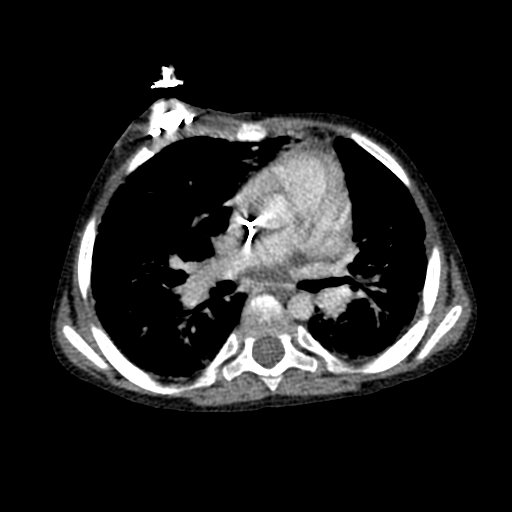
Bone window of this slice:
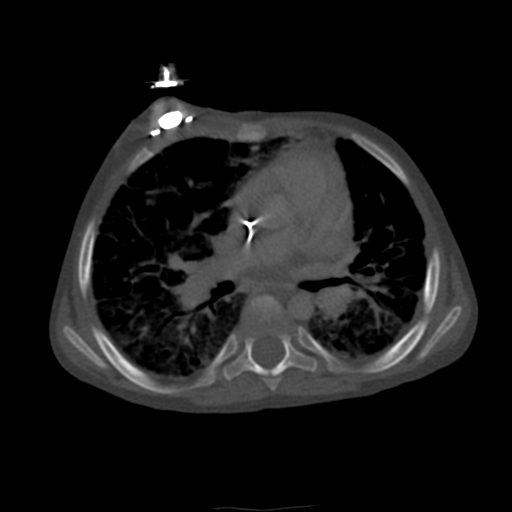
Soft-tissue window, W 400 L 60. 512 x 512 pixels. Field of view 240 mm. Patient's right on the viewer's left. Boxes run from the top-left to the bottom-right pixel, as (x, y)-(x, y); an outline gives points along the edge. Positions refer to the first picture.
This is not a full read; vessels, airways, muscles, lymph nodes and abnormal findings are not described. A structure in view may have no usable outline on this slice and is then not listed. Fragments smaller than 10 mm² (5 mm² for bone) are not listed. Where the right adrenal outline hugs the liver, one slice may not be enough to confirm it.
Transverse CT slice, male, 4 years old, with intravenous and oral contrast.
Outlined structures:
Right lung at outline (191, 138) (211, 138) (246, 145) (247, 156) (231, 157) (229, 165) (241, 163) (249, 168) (232, 184) (229, 196) (219, 204) (220, 208) (227, 209) (225, 227) (216, 233) (203, 233) (210, 254) (191, 258) (188, 254) (197, 250) (183, 245) (168, 251) (163, 263) (154, 257) (140, 261) (140, 266) (158, 266) (156, 271) (144, 271) (141, 275) (158, 277) (164, 269) (182, 273) (182, 280) (173, 285) (159, 281) (174, 298) (176, 310) (169, 320) (178, 321) (181, 328) (197, 313) (208, 314) (218, 298) (228, 300) (239, 293) (244, 300) (238, 322) (215, 355) (190, 375) (172, 376) (149, 369) (135, 359) (142, 350) (142, 342) (158, 341) (147, 321) (137, 327) (135, 337) (113, 333) (106, 328) (98, 313) (99, 301) (94, 295) (93, 258) (100, 225) (120, 187) (126, 186) (133, 173) (165, 148) with a hole (208, 210) (211, 215) (190, 236) (181, 235) (194, 212); (127, 341)-(138, 354). Heart: outline (300, 147) (326, 150) (335, 156) (339, 165) (350, 208) (351, 240) (345, 260) (335, 271) (319, 277) (246, 272) (235, 265) (228, 254) (234, 200) (267, 165) (289, 150). The spinal canal is at outline (270, 336) (275, 336) (279, 339) (283, 348) (283, 354) (275, 364) (268, 367) (257, 361) (252, 354) (254, 344) (256, 341) (260, 338). The esophagus is at (275, 288)-(289, 303). Left lung: outline (363, 302) (367, 305) (367, 308) (371, 311) (374, 318) (374, 322) (372, 324) (369, 323) (367, 327) (378, 330) (382, 325) (380, 320) (381, 316) (386, 321) (390, 318) (391, 320) (389, 324) (395, 328) (396, 332) (393, 339) (381, 349) (372, 353) (367, 353) (359, 347) (350, 345) (344, 349) (335, 347) (332, 341) (338, 336) (338, 331) (350, 322) (348, 316) (349, 313) (352, 311) (357, 312); outline (339, 138) (350, 140) (381, 163) (405, 187) (421, 217) (425, 275) (415, 292) (417, 300) (407, 321) (401, 320) (374, 297) (377, 292) (388, 293) (388, 289) (379, 284) (385, 276) (383, 272) (364, 274) (350, 269) (368, 237) (356, 239) (354, 235) (354, 204) (346, 172) (336, 150). Bones: outline (65, 326) (71, 328) (103, 361) (106, 367) (100, 367) (81, 352) (65, 335) (63, 331); outline (91, 221) (93, 221) (94, 223) (94, 239) (91, 252) (89, 282) (84, 296) (82, 294) (78, 281) (78, 258) (84, 233); outline (93, 327) (100, 330) (132, 365) (147, 375) (157, 386) (162, 388) (174, 388) (178, 391) (172, 393) (156, 392) (143, 388) (130, 381) (104, 355) (93, 335); (129, 148)-(153, 170); outline (232, 334) (234, 334) (236, 337) (235, 338) (237, 341) (237, 348) (233, 353) (215, 367) (216, 371) (214, 380) (209, 384) (193, 386) (206, 376) (208, 368); outline (283, 334) (289, 336) (291, 345) (298, 352) (316, 361) (317, 364) (313, 371) (294, 365) (289, 366) (277, 376) (279, 380) (274, 389) (272, 389) (262, 379) (260, 374) (250, 370) (243, 370) (230, 379) (227, 379) (224, 376) (224, 368) (243, 352) (245, 348) (245, 340) (247, 338) (253, 338) (251, 356) (254, 361) (266, 369) (274, 367) (285, 354) (284, 346) (281, 338) (279, 337); (236, 124)-(265, 139); (252, 295)-(279, 318); outline (299, 326) (302, 327) (315, 341) (330, 355) (340, 362) (346, 369) (340, 373) (330, 371) (328, 369) (328, 363) (323, 356) (303, 346) (298, 341) (297, 334); outline (352, 134) (356, 134) (363, 137) (389, 155) (401, 168) (408, 182) (405, 183) (390, 168) (364, 148) (352, 137); outline (434, 249) (437, 250) (439, 255) (439, 283) (433, 306) (426, 315) (428, 322) (423, 334) (411, 351) (396, 364) (381, 371) (363, 371) (426, 315) (424, 310) (423, 290) (428, 264); outline (455, 306) (459, 306) (461, 310) (453, 325) (438, 339) (423, 357) (418, 357) (436, 329) (447, 314). The skin surface is at outline (165, 96) (228, 112) (339, 114) (365, 123) (391, 139) (411, 160) (431, 191) (471, 282) (476, 319) (469, 343) (461, 354) (421, 377) (373, 393) (241, 412) (192, 412) (152, 407) (119, 397) (70, 372) (54, 351) (50, 320) (62, 265) (78, 215) (94, 179) (119, 137) (142, 112).